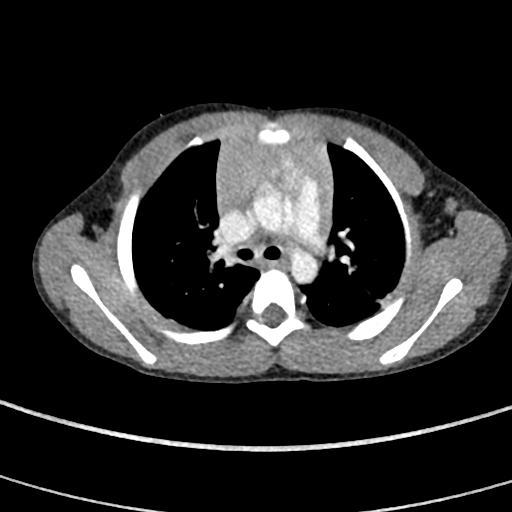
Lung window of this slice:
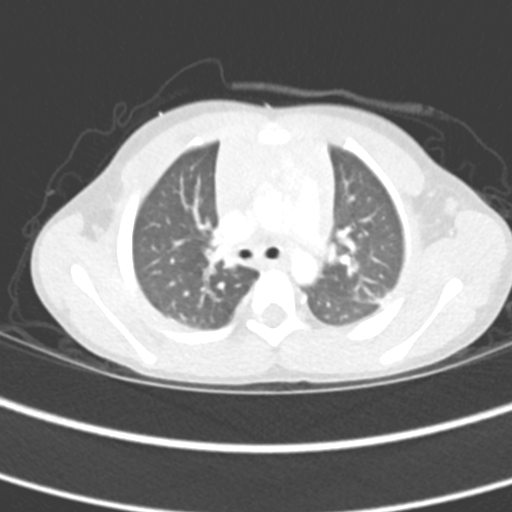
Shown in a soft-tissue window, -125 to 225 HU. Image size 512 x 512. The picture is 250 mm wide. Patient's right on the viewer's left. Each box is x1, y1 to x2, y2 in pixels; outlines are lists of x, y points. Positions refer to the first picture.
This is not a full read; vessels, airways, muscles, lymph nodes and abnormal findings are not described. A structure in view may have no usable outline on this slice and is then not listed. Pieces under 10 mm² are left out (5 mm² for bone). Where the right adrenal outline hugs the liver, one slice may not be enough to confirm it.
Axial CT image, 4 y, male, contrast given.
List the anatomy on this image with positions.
| Structure | Location |
|---|---|
| Spinal canal | x1=262 y1=303 x2=284 y2=327 |
| Right lung | outline [212, 143, 218, 145, 213, 173, 216, 225, 213, 226, 208, 219, 204, 223, 200, 220, 199, 178, 191, 206, 195, 227, 200, 232, 209, 232, 203, 250, 207, 260, 203, 280, 207, 282, 220, 264, 228, 270, 243, 266, 257, 272, 230, 319, 215, 328, 191, 325, 182, 313, 173, 317, 157, 309, 142, 290, 132, 251, 136, 217, 150, 191, 185, 152] with a hole [203, 285, 220, 300, 216, 302, 205, 294, 202, 305, 198, 307, 202, 293, 199, 289]; 29.3 cm² |
| Left lung | outline [332, 147, 357, 157, 381, 183, 399, 219, 403, 244, 401, 266, 390, 289, 382, 294, 373, 293, 362, 283, 375, 282, 363, 275, 353, 289, 354, 300, 361, 300, 358, 295, 361, 287, 367, 295, 365, 301, 376, 307, 358, 319, 338, 324, 319, 319, 312, 312, 305, 291, 324, 276, 329, 266, 341, 265, 350, 278, 360, 269, 355, 257, 358, 247, 350, 236, 352, 227, 334, 228, 336, 183, 330, 158]; x1=333 y1=237 x2=346 y2=251; 21.4 cm² |
| Thymus | outline [229, 137, 266, 146, 309, 142, 321, 148, 329, 159, 332, 176, 332, 205, 327, 234, 321, 233, 318, 184, 297, 164, 296, 156, 285, 149, 279, 151, 261, 177, 244, 210, 228, 208, 220, 215, 217, 170, 222, 144]; 11.9 cm² |
| Esophagus | x1=260 y1=259 x2=287 y2=269 |
| Bones | outline [74, 265, 78, 265, 81, 267, 87, 274, 95, 292, 104, 306, 121, 323, 134, 339, 155, 357, 155, 360, 152, 363, 146, 362, 140, 356, 129, 340, 110, 320, 96, 302, 73, 280, 71, 268]; outline [133, 196, 137, 197, 137, 205, 133, 217, 131, 230, 130, 249, 134, 287, 132, 290, 130, 290, 126, 285, 120, 270, 117, 255, 117, 244, 121, 221, 125, 209]; outline [227, 328, 229, 329, 229, 331, 223, 337, 216, 340, 199, 343, 186, 343, 178, 341, 165, 333, 168, 331, 177, 334, 191, 334, 197, 332, 215, 332]; outline [270, 270, 279, 271, 290, 286, 293, 292, 294, 317, 303, 324, 302, 327, 289, 332, 275, 345, 271, 344, 247, 326, 248, 321, 253, 320, 269, 328, 276, 328, 289, 317, 287, 312, 274, 301, 271, 301, 259, 313, 255, 312, 252, 307, 256, 284, 262, 275]; x1=260 y1=129 x2=289 y2=143; outline [348, 138, 360, 146, 378, 165, 397, 192, 407, 221, 410, 239, 409, 242, 407, 240, 404, 222, 398, 209, 398, 206, 391, 193, 375, 171, 359, 155, 344, 146]; outline [399, 299, 401, 299, 401, 303, 398, 310, 389, 322, 378, 333, 369, 338, 363, 339, 352, 339, 349, 336, 349, 334, 362, 322, 381, 313, 388, 306]; outline [454, 278, 458, 279, 461, 282, 461, 289, 444, 304, 415, 339, 407, 352, 400, 359, 387, 363, 382, 363, 380, 361, 380, 358, 387, 351, 401, 344, 411, 337, 428, 320, 438, 304, 444, 287, 450, 280] |
| Skin surface | outline [204, 102, 233, 102, 271, 108, 342, 107, 371, 114, 395, 126, 510, 225, 510, 296, 479, 335, 450, 355, 415, 369, 367, 379, 326, 383, 194, 383, 145, 375, 89, 349, 66, 330, 38, 293, 32, 269, 36, 242, 50, 220, 102, 173, 138, 130, 163, 114] |